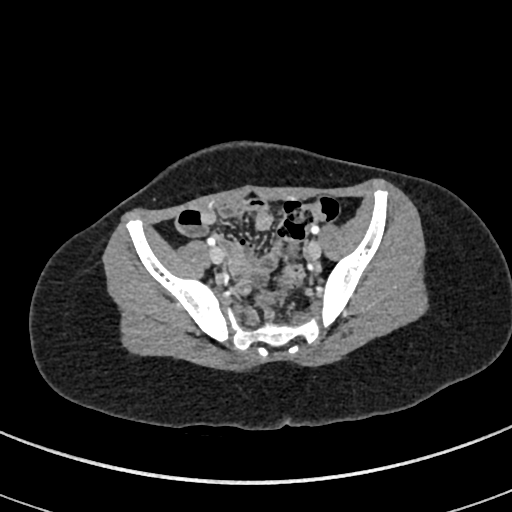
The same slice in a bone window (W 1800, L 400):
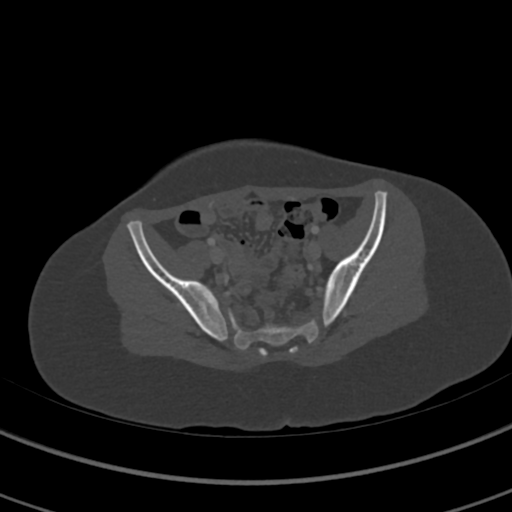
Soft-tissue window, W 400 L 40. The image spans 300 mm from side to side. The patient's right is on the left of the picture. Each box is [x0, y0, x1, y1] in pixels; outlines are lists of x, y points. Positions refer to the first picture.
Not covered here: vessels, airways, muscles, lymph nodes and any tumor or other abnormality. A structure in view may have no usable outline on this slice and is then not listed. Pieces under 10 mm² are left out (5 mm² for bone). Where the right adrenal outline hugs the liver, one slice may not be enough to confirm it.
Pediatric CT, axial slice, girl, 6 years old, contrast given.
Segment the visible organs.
Small intestine: outline 248,197 259,197 268,202 273,215 273,223 269,229 264,231 255,230 254,224 257,213 255,210 247,210 238,216 216,219 208,226 208,233 203,237 184,235 174,226 174,220 177,214 185,208 200,210 214,209; outline 240,238 246,238 253,243 254,255 257,258 262,257 269,251 272,251 280,258 278,266 271,272 268,284 262,288 254,288 245,297 239,295 234,289 234,281 228,267 228,261 234,255 236,251 236,242
Large intestine: [211, 232, 235, 256]; outline 319,194 336,198 340,204 340,215 334,221 317,222 308,230 299,251 305,278 297,290 279,303 270,306 274,312 274,318 265,320 263,310 253,301 253,298 262,289 272,291 274,289 285,264 284,259 273,249 274,228 282,216 280,204 285,200 301,200 305,205 310,204
Bones: outline 131,220 139,220 142,223 143,234 150,249 172,275 182,279 194,279 211,291 225,320 227,337 224,340 220,341 206,333 179,300 146,269 126,226; outline 228,310 233,315 237,326 243,332 254,332 261,328 264,328 267,325 275,327 284,326 289,328 297,328 313,320 317,326 317,335 311,342 309,342 306,336 302,333 299,333 291,337 284,343 280,344 272,344 264,340 256,339 251,341 246,348 241,349 237,347 234,342 234,336 237,331 232,326; [259, 348, 267, 356]; [289, 346, 297, 352]; outline 378,190 387,192 382,237 344,307 325,326 322,310 326,283 338,262 353,252 364,238 372,218 375,202 374,193
Skin surface: outline 237,140 287,144 394,170 429,180 455,194 482,220 510,263 510,344 480,372 409,409 321,427 286,427 270,431 159,427 93,411 59,395 38,370 28,327 32,294 48,260 72,236 176,160 208,146